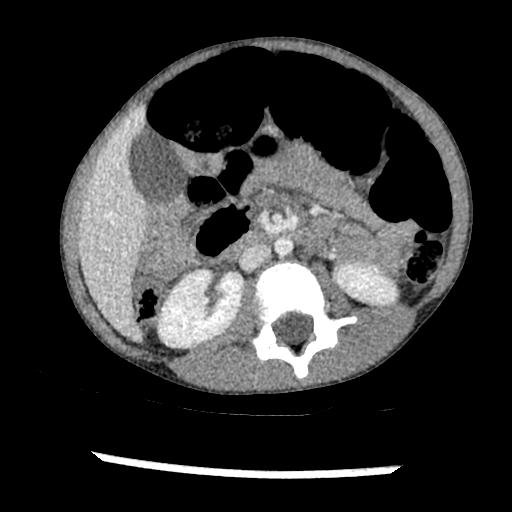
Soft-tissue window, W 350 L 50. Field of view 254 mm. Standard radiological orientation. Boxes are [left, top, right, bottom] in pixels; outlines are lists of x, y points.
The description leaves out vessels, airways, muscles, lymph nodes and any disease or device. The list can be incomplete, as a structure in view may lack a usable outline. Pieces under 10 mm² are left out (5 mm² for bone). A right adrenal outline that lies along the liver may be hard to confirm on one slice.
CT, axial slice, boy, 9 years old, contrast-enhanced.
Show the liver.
Outline 142,103 143,125 130,137 124,155 129,184 136,197 149,209 131,280 133,316 142,338 140,342 133,342 108,322 88,291 80,261 79,223 100,150 121,119.
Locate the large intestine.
At [133, 275, 169, 333]; outline 244,45 310,52 356,68 378,81 392,101 427,133 443,160 453,199 453,222 447,249 438,273 429,284 414,286 404,275 406,259 415,238 414,223 409,220 390,223 377,216 354,178 332,166 304,141 282,138 272,155 254,163 235,196 204,210 188,200 185,192 190,179 201,173 218,175 223,155 220,152 192,151 149,129 146,120 148,101 162,84 186,68 224,50.
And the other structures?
Gallbladder: outline 142,131 152,132 165,139 180,158 187,176 187,183 181,194 173,201 159,207 150,206 140,198 128,173 128,147 133,136
Small intestine: outline 283,140 303,142 333,169 349,175 370,211 381,221 390,225 412,223 413,239 402,267 404,284 373,263 329,261 313,255 307,249 314,240 313,232 301,225 299,214 288,207 263,208 255,221 256,231 233,243 223,261 214,267 190,267 169,282 137,269 152,209 166,207 181,196 199,212 232,200 244,188 257,162 273,156 with a hole 313,203 341,211 346,217 318,216 310,220 308,210; outline 170,142 198,154 220,153 222,155 222,159 219,167 219,172 217,174 198,172 189,176 182,159
Right kidney: outline 199,269 209,269 214,273 204,292 210,298 206,304 208,308 218,298 213,287 222,273 234,271 243,277 243,289 236,315 229,327 215,337 189,348 168,347 161,342 156,332 160,308 175,284 186,274
Duodenum: outline 294,229 303,229 308,231 311,235 311,240 305,243 298,241 287,235 282,235 278,237 273,243 261,241 247,246 236,260 231,260 228,258 230,250 233,246 248,236 255,234 270,235
Left kidney: [332, 262, 401, 306]
Bones: outline 285,263 298,264 313,275 323,297 323,313 328,319 355,318 352,323 341,325 336,330 337,342 332,347 317,351 309,359 307,373 303,377 297,376 294,367 285,360 261,359 254,344 265,324 262,318 264,307 257,295 258,281 267,269 with a hole 290,309 308,313 314,319 316,338 299,357 276,344 270,326 281,313
Skin surface: outline 264,35 301,36 337,45 378,65 421,97 444,122 461,154 471,193 471,234 461,271 444,299 411,338 378,366 341,383 314,389 256,395 215,394 159,377 119,356 94,335 78,313 66,285 59,246 60,216 68,185 84,154 116,112 149,78 172,61 201,47